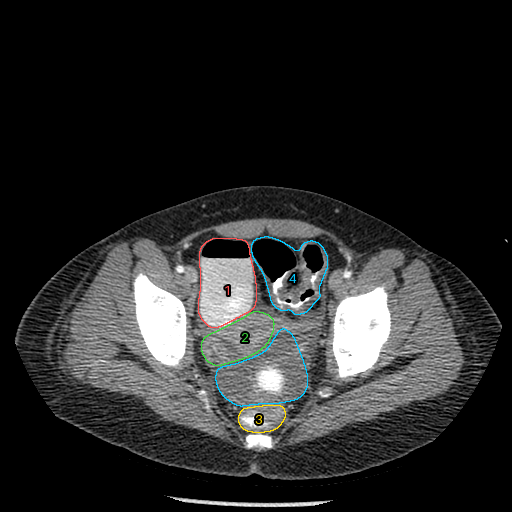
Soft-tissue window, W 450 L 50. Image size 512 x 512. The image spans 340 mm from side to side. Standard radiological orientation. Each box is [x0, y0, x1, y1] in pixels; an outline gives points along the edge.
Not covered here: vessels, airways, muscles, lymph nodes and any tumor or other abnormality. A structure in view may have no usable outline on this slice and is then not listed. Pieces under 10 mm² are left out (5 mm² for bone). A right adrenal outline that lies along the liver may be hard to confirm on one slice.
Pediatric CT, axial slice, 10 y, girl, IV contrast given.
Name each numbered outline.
1: small intestine
2: uterus and cervix
3: rectum
4: large intestine
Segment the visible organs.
Small intestine: outline 212,238 236,238 247,242 256,283 254,307 218,327 208,326 198,313 199,251 201,246
Uterus and cervix: outline 253,311 263,312 273,319 273,331 265,346 247,357 221,365 214,365 208,362 201,351 203,338
Large intestine: outline 282,328 292,334 303,359 307,373 307,387 304,393 290,401 242,406 226,399 216,384 217,369 261,353; outline 264,236 278,239 295,250 310,240 318,242 323,247 327,255 327,268 319,286 320,296 306,312 294,314 288,309 280,310 272,304 264,276 251,252 253,240
Rectum: [238, 405, 285, 432]
Bones: outline 140,274 154,285 175,296 184,307 186,313 185,348 183,355 175,365 168,365 156,359 148,349 140,332 136,319 134,296 134,283; [246, 434, 271, 447]; outline 377,287 383,288 386,294 390,316 388,337 370,368 342,377 338,371 332,343 336,310 347,297 367,293
Skin surface: outline 244,186 306,190 353,206 452,263 487,300 499,322 489,359 465,402 429,442 378,467 329,479 278,481 255,476 212,475 162,465 107,443 62,419 44,399 22,359 16,333 24,312 46,282 77,254 144,216 199,196